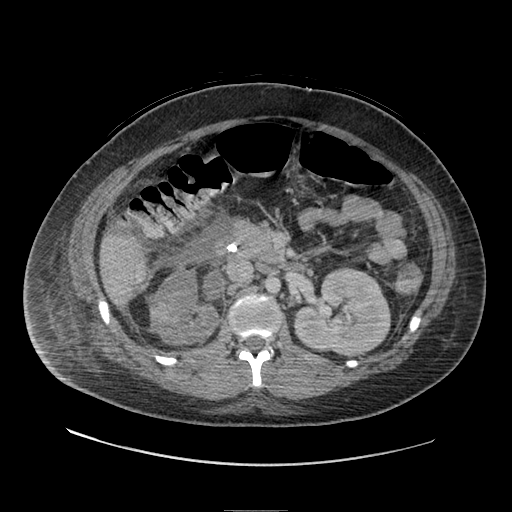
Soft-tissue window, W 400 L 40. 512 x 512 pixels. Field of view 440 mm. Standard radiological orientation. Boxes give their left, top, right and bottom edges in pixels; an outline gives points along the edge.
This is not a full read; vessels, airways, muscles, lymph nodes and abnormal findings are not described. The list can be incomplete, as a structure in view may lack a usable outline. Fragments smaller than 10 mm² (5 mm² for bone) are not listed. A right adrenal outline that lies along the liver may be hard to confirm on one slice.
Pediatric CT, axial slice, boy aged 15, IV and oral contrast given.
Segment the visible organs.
| Organ or tissue | Where |
|---|---|
| Spinal canal | left=245, top=334, right=264, bottom=350 |
| Liver | outline (107, 231) (118, 231) (133, 237) (142, 245) (147, 257) (147, 277) (142, 287) (133, 296) (118, 304) (114, 304) (110, 300) (99, 271) (101, 240) (102, 235) |
| Pancreas | outline (256, 228) (266, 229) (271, 232) (270, 242) (277, 252) (285, 258) (283, 261) (278, 263) (269, 263) (259, 259) (254, 255) (250, 247) (249, 238) (254, 229) |
| Duodenum | left=220, top=220, right=252, bottom=258 |
| Small intestine | outline (348, 193) (368, 196) (379, 202) (385, 209) (399, 213) (404, 225) (407, 248) (405, 259) (393, 259) (388, 265) (383, 266) (358, 256) (369, 242) (380, 239) (369, 219) (340, 226) (318, 223) (309, 232) (301, 229) (297, 215) (303, 208) (313, 206) (339, 210) (342, 207) (344, 196) |
| Large intestine | outline (251, 121) (282, 122) (339, 136) (384, 164) (392, 172) (394, 181) (387, 187) (369, 189) (291, 168) (279, 175) (240, 179) (185, 224) (162, 238) (145, 235) (120, 219) (118, 213) (123, 202) (139, 188) (162, 176) (176, 156) (206, 146) (224, 128); left=394, top=261, right=422, bottom=296 |
| Right kidney | outline (180, 268) (195, 271) (196, 300) (201, 304) (213, 305) (218, 315) (218, 323) (211, 335) (205, 341) (192, 345) (169, 345) (161, 339) (158, 332) (152, 331) (150, 327) (149, 303) (152, 296) (162, 282) |
| Left kidney | outline (343, 268) (358, 270) (373, 278) (389, 308) (390, 326) (385, 337) (375, 348) (358, 355) (313, 349) (300, 340) (294, 327) (297, 312) (306, 306) (325, 319) (335, 316) (338, 308) (324, 299) (321, 287) (329, 273) |
| Bones | left=99, top=302, right=109, bottom=322; left=156, top=356, right=175, bottom=364; outline (247, 296) (252, 299) (245, 299) (238, 305) (236, 305) (236, 303) (239, 300) (243, 300); outline (243, 350) (248, 351) (254, 358) (264, 350) (266, 350) (270, 354) (269, 359) (265, 360) (261, 365) (261, 382) (259, 385) (253, 384) (251, 366) (249, 362) (239, 357) (240, 352); outline (252, 329) (268, 330) (271, 333) (265, 337) (258, 333) (251, 333) (246, 336) (243, 336) (240, 333); left=255, top=296, right=266, bottom=301; left=347, top=361, right=356, bottom=366; left=410, top=317, right=419, bottom=330 |
| Skin surface | outline (255, 80) (333, 90) (366, 100) (406, 124) (441, 161) (467, 203) (485, 260) (483, 312) (467, 352) (444, 378) (401, 405) (370, 417) (327, 425) (195, 425) (135, 413) (66, 385) (48, 370) (36, 353) (28, 335) (22, 304) (26, 263) (48, 210) (88, 158) (115, 132) (149, 108) (206, 86) |